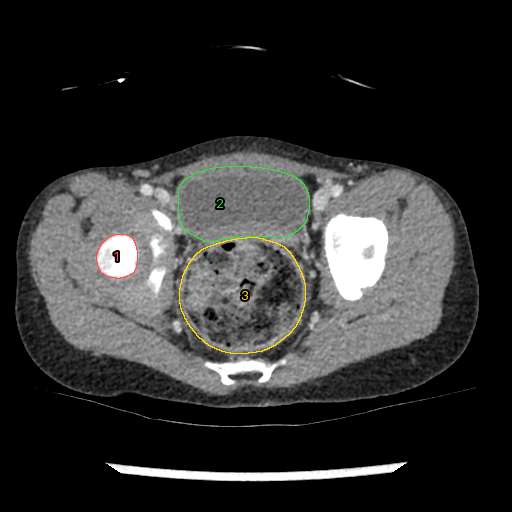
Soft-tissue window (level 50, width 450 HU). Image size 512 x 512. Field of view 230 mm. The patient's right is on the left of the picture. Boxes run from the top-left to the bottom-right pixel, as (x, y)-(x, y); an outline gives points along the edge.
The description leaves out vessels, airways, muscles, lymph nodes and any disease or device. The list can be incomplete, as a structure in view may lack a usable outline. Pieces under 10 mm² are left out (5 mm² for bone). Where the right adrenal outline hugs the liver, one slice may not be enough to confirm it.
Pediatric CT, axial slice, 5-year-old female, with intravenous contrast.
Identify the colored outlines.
1: right femoral head
2: urinary bladder
3: rectum
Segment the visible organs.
Right femoral head: (96, 234)-(137, 278); 3.2 cm²
Urinary bladder: outline (224, 166) (268, 168) (299, 179) (309, 195) (305, 223) (289, 236) (238, 236) (216, 241) (203, 241) (186, 231) (178, 215) (180, 184) (196, 172); 17.1 cm²
Rectum: outline (246, 237) (276, 242) (291, 253) (304, 279) (305, 301) (296, 326) (275, 345) (262, 351) (230, 353) (208, 345) (192, 330) (180, 308) (179, 288) (184, 270) (197, 252) (219, 242); 23.9 cm²
Uterus and cervix: (272, 238)-(289, 243)
Other bones: (148, 269)-(165, 293); (150, 237)-(163, 257); (152, 210)-(171, 230); outline (243, 360) (262, 362) (266, 366) (271, 366) (274, 364) (276, 365) (266, 381) (259, 381) (259, 379) (263, 375) (263, 373) (259, 370) (243, 370) (234, 373) (229, 373) (227, 375) (233, 381) (233, 383) (230, 384) (223, 383) (221, 381) (221, 376) (215, 370) (205, 365) (207, 362) (212, 364) (224, 364) (236, 363); outline (339, 214) (362, 218) (373, 217) (380, 220) (388, 235) (381, 274) (373, 285) (361, 288) (361, 296) (354, 300) (344, 298) (338, 291) (326, 256) (325, 229) (330, 220)
Skin surface: outline (232, 136) (272, 138) (335, 156) (401, 166) (426, 176) (447, 192) (467, 230) (478, 286) (475, 325) (467, 345) (453, 363) (427, 382) (394, 395) (339, 403) (242, 408) (205, 407) (142, 396) (89, 395) (61, 385) (35, 363) (22, 341) (16, 320) (16, 250) (24, 216) (39, 193) (55, 180) (79, 170) (142, 162) (195, 144)